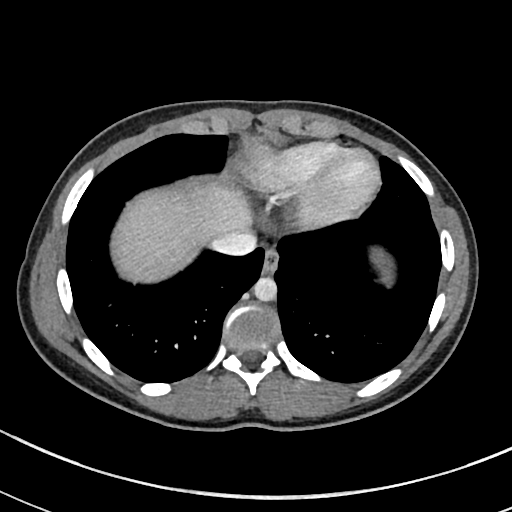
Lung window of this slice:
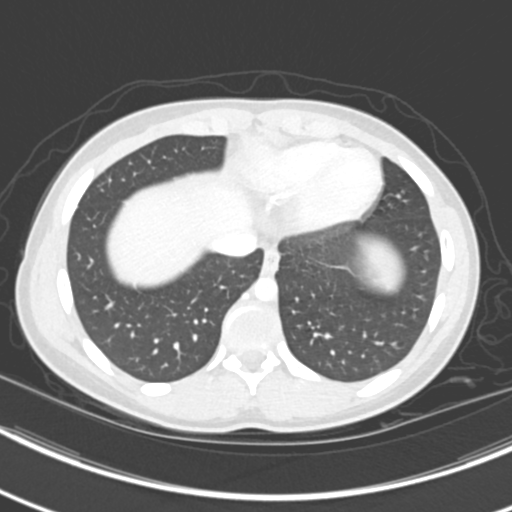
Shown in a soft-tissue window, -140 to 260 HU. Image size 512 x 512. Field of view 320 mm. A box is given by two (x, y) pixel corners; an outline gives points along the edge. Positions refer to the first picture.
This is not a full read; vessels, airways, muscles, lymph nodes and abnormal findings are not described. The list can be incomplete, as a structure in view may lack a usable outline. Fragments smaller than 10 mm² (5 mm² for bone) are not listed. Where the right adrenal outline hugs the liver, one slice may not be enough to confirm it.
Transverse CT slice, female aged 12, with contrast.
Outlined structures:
Spinal canal: (242, 350)-(263, 368)
Right lung: outline (173, 134) (225, 137) (223, 163) (215, 171) (186, 173) (170, 181) (144, 187) (123, 201) (107, 234) (107, 259) (115, 277) (134, 288) (165, 284) (185, 272) (205, 252) (239, 257) (247, 256) (258, 248) (263, 251) (263, 262) (259, 276) (223, 316) (219, 342) (211, 358) (201, 368) (174, 381) (143, 381) (117, 367) (85, 331) (74, 306) (66, 248) (70, 221) (92, 181) (127, 154)
Left lung: outline (383, 157) (402, 168) (427, 201) (441, 255) (435, 296) (425, 326) (400, 361) (360, 381) (337, 381) (299, 361) (288, 348) (278, 312) (278, 284) (274, 278) (280, 261) (278, 245) (288, 236) (359, 220) (375, 202) (384, 184) (380, 165) with a hole (366, 238) (387, 243) (398, 255) (402, 279) (395, 290) (386, 292) (372, 286) (363, 275) (359, 242)
Heart: outline (324, 137) (354, 141) (371, 151) (380, 173) (375, 195) (352, 217) (288, 233) (267, 233) (246, 197) (241, 170) (252, 160) (270, 152)
Esophagus: (261, 249)-(278, 276)
Liver: outline (206, 175) (218, 176) (240, 188) (251, 216) (251, 225) (217, 235) (182, 270) (164, 280) (136, 283) (123, 279) (113, 266) (109, 240) (129, 200) (152, 188)
Bones: (57, 270)-(72, 312); outline (90, 169) (92, 171) (91, 179) (80, 196) (71, 215) (67, 221) (63, 223) (62, 212) (66, 199) (75, 183); outline (85, 339) (89, 340) (105, 357) (109, 364) (109, 368) (112, 372) (111, 374) (105, 372) (89, 357) (83, 346) (83, 341); (141, 383)-(170, 396); (208, 346)-(225, 369); outline (269, 351) (279, 360) (279, 363) (273, 366) (271, 370) (257, 383) (255, 387) (256, 391) (254, 394) (250, 393) (249, 386) (239, 374) (226, 368) (223, 365) (223, 361) (231, 355) (233, 355) (240, 362) (241, 365) (239, 369) (241, 371) (251, 374) (261, 373) (264, 370) (261, 365) (266, 359); outline (243, 307) (249, 307) (249, 309) (237, 315) (227, 326) (226, 324) (232, 313) (237, 309); outline (282, 341) (285, 344) (288, 352) (299, 363) (315, 373) (319, 378) (318, 380) (306, 379) (298, 375) (295, 375) (290, 371) (278, 351) (278, 344); outline (396, 369) (399, 370) (400, 373) (396, 379) (387, 387) (372, 395) (358, 395) (358, 392) (360, 390) (376, 378); outline (401, 157) (414, 164) (426, 176) (431, 184) (433, 191) (432, 194) (430, 195) (426, 193) (420, 187) (402, 165) (399, 159); outline (440, 294) (443, 294) (445, 298) (444, 307) (434, 328) (430, 330) (430, 314) (434, 302); (440, 230)-(454, 270)
Skin surface: outline (196, 100) (308, 100) (349, 108) (394, 129) (448, 181) (461, 200) (473, 228) (479, 265) (477, 289) (469, 320) (455, 349) (418, 390) (383, 411) (330, 427) (302, 431) (258, 427) (191, 431) (155, 423) (97, 399) (59, 375) (37, 353) (20, 321) (16, 286) (30, 233) (56, 180) (73, 157) (113, 123) (148, 108)